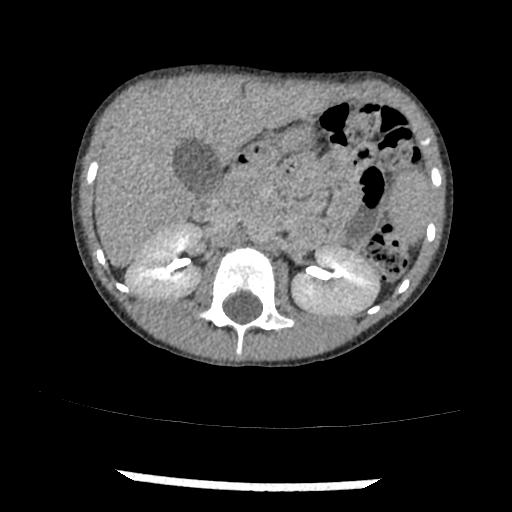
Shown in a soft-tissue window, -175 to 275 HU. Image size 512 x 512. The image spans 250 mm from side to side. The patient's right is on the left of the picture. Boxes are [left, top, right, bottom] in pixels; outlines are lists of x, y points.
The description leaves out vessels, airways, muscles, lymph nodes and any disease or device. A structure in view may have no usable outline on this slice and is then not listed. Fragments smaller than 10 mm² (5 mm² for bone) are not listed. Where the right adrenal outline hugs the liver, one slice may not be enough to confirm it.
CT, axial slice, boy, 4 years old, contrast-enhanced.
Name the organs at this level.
Spinal canal, liver, gallbladder, spleen, stomach, pancreas, duodenum, small intestine, large intestine, right kidney and left kidney.
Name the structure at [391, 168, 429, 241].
Spleen.
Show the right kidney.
Outline 180,223 199,226 202,237 199,241 188,245 165,268 174,271 183,266 195,265 201,270 199,282 192,291 178,299 142,299 132,296 124,280 130,264 155,234 168,226.
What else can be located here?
- Spinal canal: [223, 291, 261, 324]
- Liver: outline 190,87 347,96 277,127 263,127 241,143 225,165 208,140 195,135 180,138 171,151 170,164 180,186 192,197 189,213 185,220 155,232 126,265 117,266 108,258 96,226 96,186 104,144 122,114 138,99 160,90
- Gallbladder: [172, 137, 221, 196]
- Stomach: outline 301,124 308,125 315,133 315,140 308,147 290,153 270,164 256,164 248,158 246,154 246,149 248,147 279,132
- Pancreas: [211, 165, 275, 214]
- Duodenum: [192, 198, 210, 222]; [227, 150, 249, 173]
- Small intestine: outline 364,142 375,146 384,192 379,201 375,226 364,240 360,252 336,242 304,249 290,241 283,232 264,225 238,223 238,212 253,205 261,191 273,183 278,166 286,157 317,143 351,151
- Large intestine: outline 355,98 383,102 398,109 410,122 421,150 419,162 399,174 390,195 392,225 410,254 404,273 391,282 382,279 364,252 364,245 376,227 379,207 386,193 377,146 368,140 351,149 331,145 318,123 318,116 324,110
- Left kidney: outline 324,244 334,244 353,250 366,259 377,272 380,288 372,304 365,310 357,314 319,314 306,311 294,302 290,283 296,274 303,272 323,281 334,275 335,271 332,268 321,267 314,257 315,249
- Bones: [87, 162, 97, 183]; [96, 249, 105, 264]; [116, 283, 128, 292]; outline 240,248 256,250 267,258 273,274 275,309 279,315 292,320 293,324 268,330 255,325 247,327 242,337 241,351 238,353 236,351 237,330 231,324 217,326 210,319 200,315 211,307 213,283 222,259 228,253 with a hole 238,287 249,289 261,300 263,306 261,314 245,325 232,321 222,309 225,297; [368, 306, 379, 314]; [398, 279, 409, 292]; [422, 139, 429, 144]; [427, 223, 435, 241]; [431, 168, 441, 186]
- Skin surface: outline 198,63 234,63 286,70 378,72 406,87 434,121 447,151 452,176 452,214 445,251 435,274 419,297 361,345 335,357 293,366 205,363 146,341 128,328 98,293 80,257 72,222 72,180 86,127 101,103 131,78 159,68